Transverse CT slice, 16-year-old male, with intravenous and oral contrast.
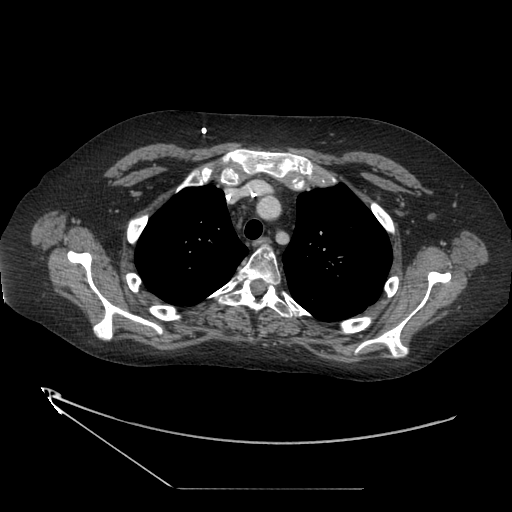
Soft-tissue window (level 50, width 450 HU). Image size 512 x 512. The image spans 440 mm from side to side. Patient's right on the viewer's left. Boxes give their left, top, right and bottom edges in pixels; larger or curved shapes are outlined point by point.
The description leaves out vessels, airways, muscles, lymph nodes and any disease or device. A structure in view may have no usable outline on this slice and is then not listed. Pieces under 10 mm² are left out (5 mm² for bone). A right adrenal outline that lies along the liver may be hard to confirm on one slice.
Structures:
| Organ or tissue | Where |
|---|---|
| Spinal canal | outline (257, 279) (262, 280) (266, 286) (266, 290) (263, 295) (255, 297) (251, 293) (251, 286) (252, 283) |
| Right lung | outline (208, 185) (223, 193) (231, 225) (247, 254) (229, 279) (206, 297) (192, 305) (175, 305) (147, 287) (134, 262) (136, 247) (148, 221) (170, 199) (185, 188) |
| Left lung | outline (339, 184) (353, 193) (385, 231) (391, 247) (391, 264) (379, 296) (372, 303) (344, 319) (325, 321) (315, 317) (292, 296) (282, 255) (296, 227) (299, 195) |
| Esophagus | left=253, top=238, right=268, bottom=245 |
| Bones | outline (71, 250) (76, 253) (87, 252) (91, 255) (92, 260) (90, 270) (92, 274) (92, 281) (98, 291) (112, 305) (135, 316) (153, 322) (162, 329) (162, 332) (158, 333) (151, 326) (136, 322) (120, 313) (114, 312) (112, 314) (112, 336) (109, 339) (99, 337) (94, 331) (94, 326) (103, 319) (105, 308) (97, 294) (90, 287) (83, 266) (80, 263) (74, 264) (68, 260) (67, 253); outline (129, 273) (136, 274) (140, 279) (138, 290) (136, 292) (132, 291) (129, 288) (126, 281) (125, 277); outline (143, 216) (147, 216) (147, 221) (137, 238) (133, 242) (130, 242) (127, 238) (128, 225) (132, 220); outline (154, 305) (171, 306) (174, 309) (175, 314) (179, 317) (177, 319) (172, 320) (160, 319) (150, 311) (150, 308); outline (204, 167) (211, 171) (206, 181) (200, 185) (186, 185) (176, 191) (176, 189) (184, 182) (191, 173) (196, 170) (200, 172); outline (264, 244) (272, 247) (272, 256) (275, 258) (281, 273) (280, 281) (272, 284) (275, 294) (284, 301) (284, 292) (309, 315) (293, 314) (287, 317) (280, 315) (267, 304) (256, 309) (245, 304) (233, 306) (220, 303) (214, 296) (210, 297) (227, 283) (234, 281) (237, 282) (236, 284) (226, 293) (230, 299) (236, 302) (239, 301) (241, 295) (233, 292) (242, 288) (246, 278) (239, 281) (237, 276) (251, 256) with a hole (259, 279) (271, 285) (268, 287) (262, 301) (257, 304) (253, 301) (254, 298) (249, 290) (249, 283); outline (230, 169) (232, 169) (233, 172) (237, 174) (238, 179) (233, 181) (228, 186) (221, 180) (224, 172); outline (235, 149) (289, 153) (302, 156) (306, 158) (313, 167) (311, 175) (310, 176) (306, 173) (303, 174) (295, 170) (289, 171) (281, 178) (265, 171) (247, 173) (240, 164) (233, 161) (231, 158) (227, 161) (222, 159) (229, 152); left=292, top=178, right=303, bottom=187; outline (358, 317) (368, 317) (370, 319) (370, 322) (362, 330) (353, 333) (345, 333) (342, 327) (342, 323) (346, 320); outline (431, 271) (436, 271) (440, 273) (449, 272) (451, 278) (448, 283) (436, 282) (431, 287) (426, 302) (410, 317) (402, 328) (400, 332) (400, 342) (407, 349) (407, 352) (403, 355) (394, 356) (389, 347) (383, 342) (371, 343) (355, 352) (356, 348) (363, 342) (375, 339) (394, 328) (419, 305) (428, 288) (427, 275); outline (373, 203) (378, 205) (390, 217) (394, 228) (392, 232) (387, 230) (373, 213) (371, 209) (371, 205); outline (393, 276) (396, 276) (398, 278) (398, 288) (395, 293) (389, 297) (384, 286) (388, 279) |
| Skin surface | outline (161, 110) (355, 116) (394, 124) (423, 137) (453, 159) (489, 193) (510, 229) (510, 289) (505, 304) (485, 323) (424, 367) (401, 377) (379, 381) (353, 381) (315, 373) (217, 365) (139, 367) (106, 361) (82, 351) (19, 314) (4, 300) (0, 272) (1, 233) (24, 195) (83, 144) (124, 120) |